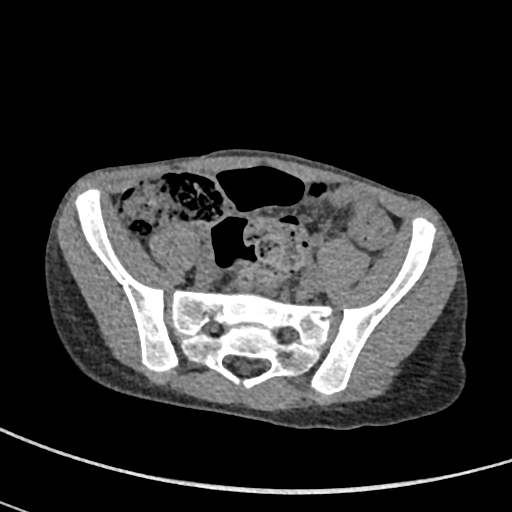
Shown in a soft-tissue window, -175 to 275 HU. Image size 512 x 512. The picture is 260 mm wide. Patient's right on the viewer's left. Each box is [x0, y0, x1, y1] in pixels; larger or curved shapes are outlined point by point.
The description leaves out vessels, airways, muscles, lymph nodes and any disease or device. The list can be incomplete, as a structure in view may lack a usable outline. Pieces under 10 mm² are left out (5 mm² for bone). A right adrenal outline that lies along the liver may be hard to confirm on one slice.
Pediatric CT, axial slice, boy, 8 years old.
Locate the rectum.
Outline 283,212 298,214 306,221 312,244 307,259 284,282 277,295 225,291 225,286 233,274 259,264 262,260 258,243 249,231 254,216.
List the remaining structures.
Large bowel: outline 254,164 269,164 303,178 306,181 305,194 300,206 256,211 249,221 247,234 257,246 259,261 226,271 215,283 195,272 201,247 198,224 162,227 142,241 126,228 116,213 118,192 142,174 168,168 189,168 215,180 214,172 217,170; outline 341,184 355,186 373,193 377,197 377,204 388,212 393,224 395,237 386,247 378,250 367,250 351,239 348,228 355,204 351,202 343,206 335,206 330,202 334,191
Small bowel: [304, 180, 330, 206]
Bone: outline 90,189 99,192 105,232 122,267 139,283 163,292 163,322 177,358 176,365 167,370 156,371 142,362 137,324 123,285 92,249 83,232 75,202 79,195; outline 176,291 253,295 282,304 328,307 333,321 326,339 315,347 318,353 316,361 306,371 299,375 275,375 241,388 204,362 189,359 182,344 191,336 179,331 172,317 with a hole 216,320 223,322 227,330 218,340 209,341 195,334 204,323 with a hole 279,325 293,326 300,333 302,343 278,344 269,330 with a hole 229,353 267,358 272,366 258,377 239,380 221,365 222,358; outline 416,218 425,219 435,228 423,271 373,328 355,359 345,387 330,394 322,393 312,386 312,380 330,352 339,332 344,310 372,304 394,282 405,261 412,240 412,223
Body surface (skin): outline 232,149 286,154 336,166 414,194 439,212 459,248 468,295 465,380 451,404 431,415 392,425 348,430 294,429 119,393 93,380 71,360 52,322 44,276 50,225 68,188 84,174 100,168 174,160